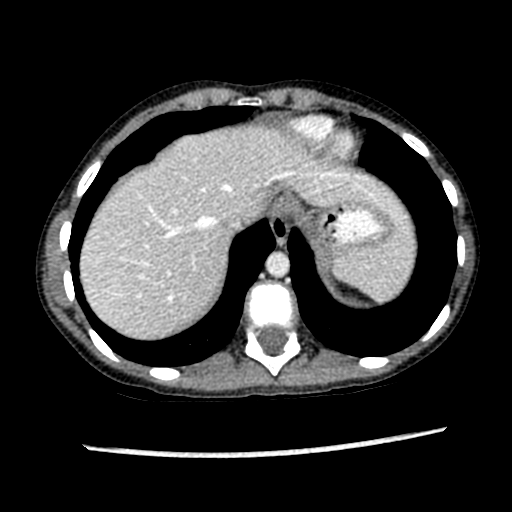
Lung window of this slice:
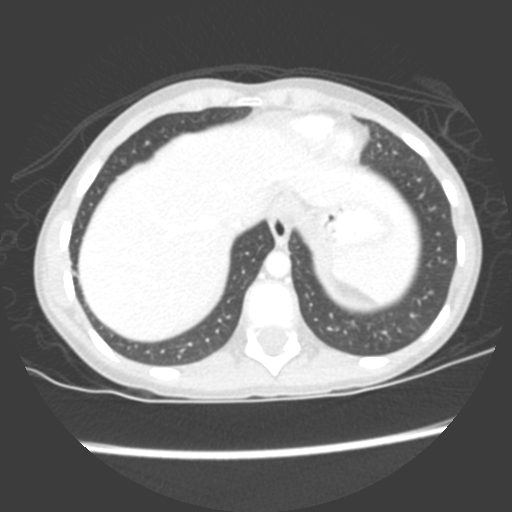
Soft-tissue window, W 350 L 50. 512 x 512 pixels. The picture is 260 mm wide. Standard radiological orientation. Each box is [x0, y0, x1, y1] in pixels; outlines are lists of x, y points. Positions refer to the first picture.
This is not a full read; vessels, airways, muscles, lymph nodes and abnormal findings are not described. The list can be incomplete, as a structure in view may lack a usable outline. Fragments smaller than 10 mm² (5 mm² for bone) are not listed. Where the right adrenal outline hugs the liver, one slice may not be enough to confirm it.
Transverse CT slice, 10 y, female, with intravenous and oral contrast.
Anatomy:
Vertebral canal at [260, 327, 286, 351]. Right lung at outline 214,106 248,106 251,111 244,118 231,123 182,133 160,147 146,161 137,163 118,175 91,215 81,239 77,266 74,269 68,249 74,219 82,198 114,149 158,116 171,112 197,112; outline 262,220 269,226 275,244 245,292 241,314 232,335 223,346 198,361 181,365 149,365 121,355 92,326 76,296 74,286 77,281 83,299 95,317 124,338 137,342 172,338 195,326 216,305 226,285 234,240; area 31.0 cm². Left lung at outline 361,118 373,120 392,132 426,162 449,203 456,237 455,269 443,306 414,341 384,355 346,353 328,346 312,332 300,313 288,249 290,234 296,230 311,252 315,274 325,291 336,303 349,310 367,312 387,306 396,301 412,281 420,251 418,226 399,193 360,163 360,153 368,139 367,127 358,120; area 38.8 cm². The heart is at [287, 113, 356, 160]; area 5.7 cm². The esophagus is at [270, 213, 289, 242]; area 1.1 cm². Liver at outline 237,124 277,128 323,164 355,166 373,174 400,198 415,226 396,227 383,212 368,203 347,200 319,208 287,187 278,188 259,214 231,234 220,293 201,318 186,329 159,339 136,339 115,331 93,312 80,280 83,241 100,205 128,177 155,165 180,137; area 85.8 cm². Spleen at outline 400,229 410,229 416,233 416,253 410,277 394,298 387,301 376,299 336,276 334,260 339,252 379,244; area 10.1 cm². The stomach is at outline 285,193 293,195 316,213 341,203 368,206 385,217 390,224 390,229 384,237 376,241 327,249 297,218 278,206 279,196; area 9.1 cm². Bone at [60, 222, 71, 249]; [64, 272, 73, 299]; [78, 162, 99, 194]; outline 91,330 95,332 105,343 116,358 116,360 111,359 102,353 95,346 90,335; [150, 368, 178, 380]; [240, 97, 259, 105]; outline 249,334 253,335 262,352 266,356 275,357 281,355 284,352 284,347 291,334 295,335 299,345 299,349 279,368 275,374 273,374 260,361 247,354 246,345 248,343; [250, 284, 290, 324]; [360, 358, 386, 368]; [404, 134, 427, 155]; outline 446,306 449,309 449,314 447,318 439,329 430,337 425,339 424,337; [443, 180, 457, 205]; [458, 237, 464, 263]. Body surface (skin): outline 293,79 338,84 384,104 418,129 455,172 475,220 479,263 470,297 453,330 432,352 392,377 366,386 311,397 199,401 153,393 102,374 84,360 54,326 42,306 36,286 35,263 40,235 54,202 72,173 114,121 160,90 196,80 262,84.